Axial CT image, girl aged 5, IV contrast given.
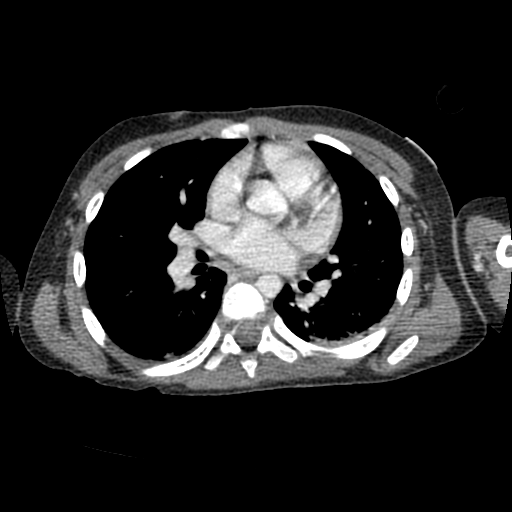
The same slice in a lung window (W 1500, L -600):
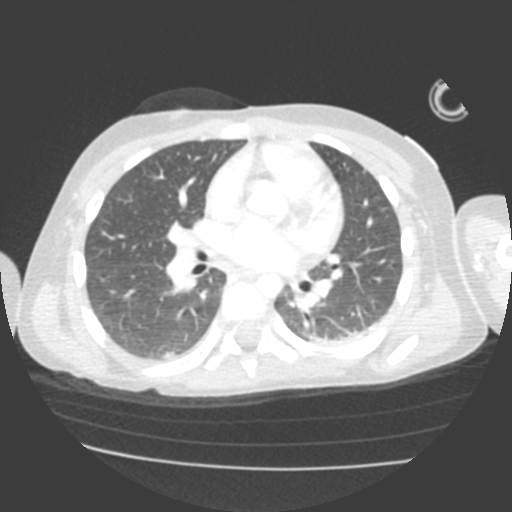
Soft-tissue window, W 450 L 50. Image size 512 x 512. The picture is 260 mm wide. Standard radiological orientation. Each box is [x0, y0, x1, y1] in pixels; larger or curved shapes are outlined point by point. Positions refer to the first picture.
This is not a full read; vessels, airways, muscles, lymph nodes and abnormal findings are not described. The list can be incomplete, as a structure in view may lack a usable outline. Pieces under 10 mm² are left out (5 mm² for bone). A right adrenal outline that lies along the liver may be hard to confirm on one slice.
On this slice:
The spinal canal is at [236, 320, 261, 345]. Right lung at outline 192,140 242,140 244,143 211,178 205,192 202,217 190,227 183,227 177,221 170,226 166,237 175,247 175,254 165,266 165,273 172,284 169,293 175,295 192,290 201,275 194,272 199,264 205,265 205,272 211,268 222,272 225,282 219,290 215,314 204,333 190,347 179,353 171,350 157,356 142,357 128,351 111,337 90,303 86,289 86,235 106,195 124,174 159,150 with a hole 191,177 194,182 186,189 188,201 181,206 177,192. Left lung: outline 314,142 350,156 371,174 393,208 399,224 401,275 391,304 371,324 359,330 344,329 334,337 319,335 314,320 305,317 301,331 295,333 274,306 280,295 290,294 287,304 303,316 308,315 313,308 325,304 324,299 334,281 342,276 339,267 333,269 328,277 320,279 313,279 309,273 323,261 330,266 340,262 340,256 333,252 333,248 344,223 340,187 313,149 311,144. Heart at outline 264,143 290,144 310,151 327,170 338,194 338,216 329,244 313,262 296,272 278,272 241,263 216,248 205,232 206,201 214,178 235,155. Esophagus at [234, 269, 247, 278]. Bones at [73, 252, 85, 285]; outline 84,308 88,309 93,314 103,330 104,335 101,344 99,344 93,338 86,327 82,312; [85, 192, 103, 221]; [125, 149, 149, 169]; outline 214,322 216,323 220,334 207,355 196,366 183,372 171,375 150,375 145,372 146,370 151,368 172,362 190,354 199,347 205,340 210,333; [205, 357, 220, 369]; [221, 334, 239, 353]; [222, 129, 237, 137]; [223, 286, 264, 319]; [233, 124, 249, 131]; [242, 360, 256, 377]; outline 267,326 271,334 277,340 296,353 297,356 293,361 286,361 280,358 271,350 266,350 263,352 258,350 258,344 261,339 262,331; outline 275,318 281,321 294,335 300,339 322,349 310,349 309,354 303,355 297,348 275,330 273,325; [314, 134, 350, 153]; outline 381,328 384,330 385,333 380,342 371,351 360,357 350,359 342,358 339,356 338,353 332,351 341,346 360,340; [380, 176, 398, 204]; [388, 336, 417, 364]; [397, 269, 412, 303]; [401, 228, 414, 255]; [495, 235, 511, 267]. Skin surface: outline 290,104 329,106 364,116 419,146 433,161 454,200 468,202 495,198 510,210 510,304 501,320 474,348 446,363 390,381 291,387 231,395 173,395 147,388 112,387 45,365 26,348 1,300 1,258 15,266 28,261 64,183 80,157 99,136 119,122 146,114 176,110 241,110.